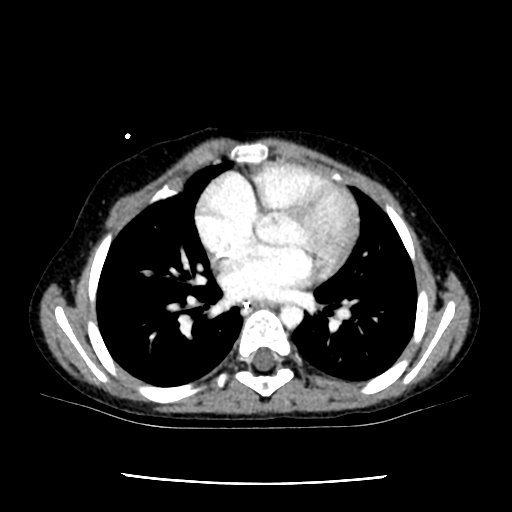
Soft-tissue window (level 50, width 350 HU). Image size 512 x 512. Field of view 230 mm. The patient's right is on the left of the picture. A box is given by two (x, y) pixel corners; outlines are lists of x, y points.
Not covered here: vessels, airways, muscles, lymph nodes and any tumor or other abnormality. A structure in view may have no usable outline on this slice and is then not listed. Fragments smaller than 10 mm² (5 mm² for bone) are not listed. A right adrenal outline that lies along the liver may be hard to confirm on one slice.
Transverse CT slice, girl aged 3, with intravenous contrast.
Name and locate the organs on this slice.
| Organ or tissue | Where |
|---|---|
| Right lung | outline (222, 165) (221, 170) (202, 186) (193, 206) (193, 225) (207, 259) (206, 268) (198, 259) (190, 260) (184, 243) (180, 241) (179, 269) (170, 264) (165, 271) (148, 267) (134, 271) (146, 278) (171, 280) (192, 288) (214, 282) (220, 295) (212, 302) (187, 293) (183, 301) (162, 305) (164, 313) (158, 319) (173, 319) (177, 330) (188, 342) (195, 340) (192, 331) (199, 320) (210, 322) (234, 308) (241, 321) (239, 330) (227, 352) (207, 371) (169, 385) (154, 383) (120, 364) (104, 340) (98, 319) (98, 286) (102, 270) (112, 245) (130, 223) (151, 206) (182, 197) (187, 192) (188, 183) (199, 173) with a hole (156, 328) (159, 332) (152, 345) (153, 354) (148, 355) (147, 336) |
| Heart | outline (270, 160) (298, 164) (343, 185) (352, 194) (358, 210) (359, 230) (349, 255) (336, 272) (313, 289) (306, 307) (252, 296) (242, 297) (236, 302) (227, 299) (214, 275) (195, 221) (198, 200) (211, 182) (229, 170) |
| Esophagus | (241, 299)-(260, 310) |
| Spinal canal | (253, 350)-(274, 370) |
| Left lung | outline (315, 319) (325, 320) (325, 327) (327, 333) (325, 338) (325, 348) (329, 354) (329, 359) (325, 363) (327, 368) (323, 368) (313, 363) (302, 352) (298, 344) (294, 340) (294, 335) (296, 332) (302, 329) (307, 323) (311, 324); outline (361, 198) (366, 198) (384, 214) (401, 241) (413, 273) (415, 315) (411, 334) (397, 356) (373, 375) (353, 377) (343, 371) (347, 368) (342, 355) (332, 353) (332, 339) (345, 322) (350, 322) (377, 351) (360, 324) (359, 316) (379, 326) (384, 319) (380, 314) (404, 306) (368, 310) (359, 305) (364, 301) (362, 297) (344, 295) (340, 299) (321, 301) (316, 294) (347, 264) (360, 241) with a hole (355, 267) (365, 273) (360, 278) (349, 278) (347, 275) |
| Bones | outline (58, 306) (63, 310) (73, 334) (86, 355) (105, 376) (105, 381) (100, 380) (94, 374) (57, 322) (55, 316) (55, 309); outline (108, 236) (110, 237) (109, 246) (99, 273) (93, 299) (90, 299) (88, 292) (88, 282) (91, 265) (98, 248); outline (90, 322) (94, 324) (101, 336) (103, 343) (111, 358) (115, 371) (114, 374) (104, 367) (92, 346) (88, 333) (88, 324); (140, 385)-(196, 402); (153, 186)-(175, 199); (230, 144)-(266, 163); outline (286, 368) (293, 374) (292, 377) (283, 385) (275, 389) (269, 395) (262, 395) (249, 386) (242, 383) (236, 377) (236, 374) (239, 372) (249, 372) (254, 377) (275, 376) (279, 370); (240, 309)-(289, 358); outline (402, 361) (406, 362) (403, 371) (387, 387) (373, 393) (365, 393) (363, 391) (364, 388) (373, 379); outline (388, 206) (399, 216) (410, 234) (414, 248) (413, 257) (406, 249) (396, 227) (388, 214); outline (451, 301) (454, 304) (453, 317) (442, 332) (439, 339) (417, 373) (412, 379) (405, 383) (405, 377) (417, 365) (428, 348) (430, 342) (435, 335) (443, 313) (448, 303); (414, 292)-(428, 341) |
| Skin surface | outline (208, 128) (297, 130) (324, 135) (372, 154) (408, 184) (457, 253) (479, 301) (479, 320) (473, 341) (446, 377) (422, 393) (374, 413) (321, 420) (201, 422) (143, 417) (107, 407) (81, 394) (54, 370) (34, 340) (29, 319) (30, 304) (44, 270) (71, 230) (88, 194) (106, 171) (128, 156) (153, 144) |